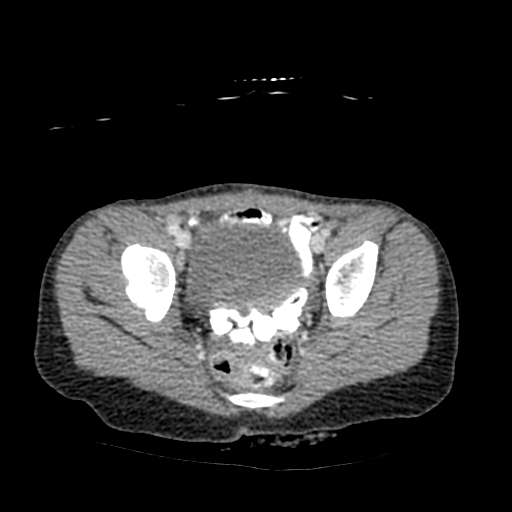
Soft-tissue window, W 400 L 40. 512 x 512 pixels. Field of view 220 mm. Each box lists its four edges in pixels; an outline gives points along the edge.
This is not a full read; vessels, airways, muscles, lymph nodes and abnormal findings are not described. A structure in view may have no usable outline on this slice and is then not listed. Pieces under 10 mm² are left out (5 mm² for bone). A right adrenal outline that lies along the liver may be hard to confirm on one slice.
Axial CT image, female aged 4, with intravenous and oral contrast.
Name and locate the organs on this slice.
- Small bowel: outline (249, 205) (257, 205) (279, 217) (314, 210) (323, 221) (322, 227) (311, 239) (316, 292) (305, 324) (297, 334) (280, 329) (271, 338) (257, 343) (234, 341) (213, 332) (206, 324) (206, 312) (217, 308) (267, 308) (283, 301) (300, 278) (300, 259) (294, 242) (282, 227) (263, 220) (224, 219) (212, 222) (198, 232) (192, 231) (188, 225) (191, 213) (218, 216) (232, 208)
- Bladder: outline (238, 221) (274, 226) (286, 235) (298, 260) (295, 283) (284, 296) (266, 305) (191, 308) (187, 303) (189, 271) (198, 242) (209, 227)
- Rectum: outline (282, 331) (287, 331) (294, 336) (297, 353) (291, 371) (275, 389) (229, 389) (211, 375) (208, 368) (208, 353) (214, 342) (256, 347) (269, 342)
- Bone: outline (134, 244) (163, 252) (169, 258) (173, 267) (175, 283) (171, 302) (163, 317) (158, 321) (149, 320) (146, 317) (145, 309) (139, 307) (128, 296) (132, 279) (126, 271) (121, 257) (125, 249); outline (247, 393) (262, 394) (283, 399) (268, 406) (249, 407) (234, 403) (229, 398) (230, 396); outline (365, 241) (370, 241) (377, 246) (372, 285) (364, 302) (352, 315) (335, 316) (328, 307) (325, 293) (328, 272) (340, 257) (359, 247)
- Body surface (skin): outline (220, 183) (261, 184) (329, 196) (382, 200) (402, 208) (425, 224) (447, 256) (458, 303) (455, 370) (449, 390) (441, 401) (421, 414) (361, 423) (310, 445) (225, 445) (176, 441) (116, 429) (85, 405) (50, 386) (40, 374) (34, 355) (38, 298) (48, 258) (67, 228) (87, 212) (116, 201) (164, 196)